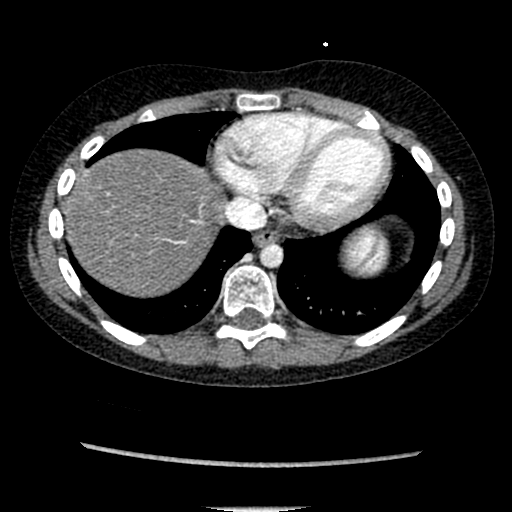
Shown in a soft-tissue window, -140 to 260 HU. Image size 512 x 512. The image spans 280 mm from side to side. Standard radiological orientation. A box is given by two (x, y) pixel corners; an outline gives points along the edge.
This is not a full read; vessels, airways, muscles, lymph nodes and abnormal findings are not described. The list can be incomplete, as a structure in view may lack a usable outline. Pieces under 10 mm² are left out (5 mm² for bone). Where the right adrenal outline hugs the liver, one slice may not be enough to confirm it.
Pediatric CT, axial slice, boy aged 10, IV contrast given.
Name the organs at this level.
Spinal canal, right lung, left lung, heart, esophagus, liver and stomach.
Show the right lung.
Outline (227, 227) (246, 232) (251, 248) (225, 269) (217, 296) (204, 314) (180, 329) (165, 332) (140, 331) (125, 325) (96, 300) (81, 279) (81, 272) (105, 289) (132, 300) (157, 300) (169, 296) (196, 275); outline (210, 112) (230, 112) (233, 115) (221, 124) (208, 139) (203, 160) (200, 163) (169, 149) (141, 145) (124, 147) (99, 157) (96, 156) (100, 149) (114, 137) (134, 126) (172, 116) (208, 114).
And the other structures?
Spinal canal: outline (247, 311) (259, 314) (262, 318) (261, 325) (249, 329) (238, 326) (235, 323) (235, 319) (238, 315)
Left lung: outline (398, 147) (420, 168) (435, 191) (439, 204) (437, 241) (426, 271) (405, 302) (368, 329) (337, 332) (298, 316) (278, 290) (278, 274) (287, 240) (320, 238) (343, 230) (335, 245) (333, 268) (337, 278) (348, 282) (384, 282) (401, 273) (413, 259) (416, 228) (410, 219) (393, 210) (366, 218) (386, 197) (398, 164)
Heart: outline (272, 111) (327, 116) (381, 136) (393, 157) (391, 179) (381, 198) (359, 217) (316, 236) (298, 235) (235, 204) (208, 166) (208, 146) (214, 134) (228, 122) (241, 116)
Esophagus: outline (265, 229) (275, 229) (278, 232) (277, 239) (273, 242) (262, 246) (256, 246) (253, 243) (252, 235) (257, 231)
Liver: outline (133, 149) (166, 152) (193, 163) (216, 182) (225, 197) (223, 222) (198, 268) (178, 287) (148, 298) (123, 294) (90, 275) (73, 252) (64, 223) (70, 194) (82, 173) (102, 158)
Stomach: outline (368, 224) (379, 226) (385, 232) (389, 246) (387, 262) (383, 270) (374, 277) (354, 277) (344, 272) (340, 267) (337, 258) (338, 248) (341, 241) (349, 232)
Bones: outline (54, 209) (56, 209) (59, 212) (63, 224) (63, 232) (58, 238) (52, 236) (48, 226) (49, 215); (57, 169)-(75, 194); outline (60, 258) (66, 260) (75, 273) (79, 281) (79, 294) (77, 294) (65, 280) (59, 267); (81, 136)-(103, 158); outline (103, 321) (108, 321) (116, 324) (142, 337) (144, 341) (138, 345) (126, 343) (118, 339) (106, 330) (102, 325); (140, 110)-(155, 120); outline (269, 323) (276, 324) (279, 326) (285, 332) (285, 335) (283, 337) (264, 337) (250, 348) (247, 348) (237, 338) (219, 337) (217, 335) (217, 332) (224, 325) (249, 331) (259, 329); outline (247, 264) (262, 270) (270, 277) (273, 283) (272, 285) (275, 289) (273, 310) (268, 315) (249, 307) (244, 307) (237, 314) (233, 315) (228, 315) (224, 310) (224, 298) (221, 295) (224, 277) (234, 265) (239, 267); outline (248, 93) (254, 95) (276, 93) (280, 98) (280, 103) (277, 106) (270, 109) (241, 110) (238, 105) (238, 98) (239, 96); outline (398, 316) (403, 316) (404, 320) (389, 335) (370, 345) (362, 346) (356, 343) (356, 340) (358, 338); (357, 111)-(379, 130); (411, 146)-(432, 172); (422, 261)-(441, 293); (437, 182)-(451, 206); (440, 218)-(454, 245)
Skin surface: outline (313, 60) (363, 62) (404, 76) (435, 99) (473, 150) (491, 195) (493, 260) (483, 295) (457, 326) (415, 355) (359, 375) (285, 387) (219, 387) (154, 377) (98, 359) (64, 340) (34, 312) (18, 285) (10, 256) (12, 205) (31, 151) (70, 102) (100, 80) (139, 66) (190, 64) (233, 70) (271, 70)